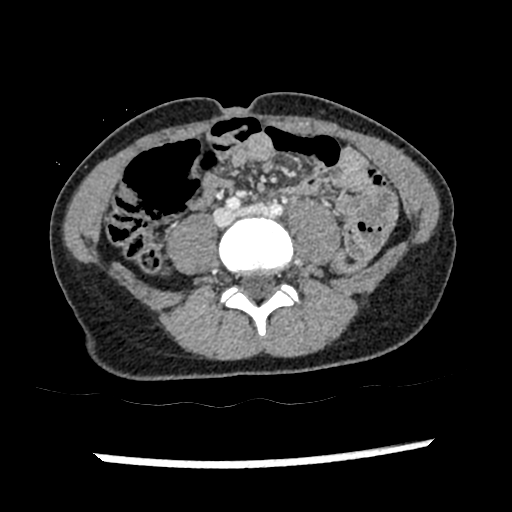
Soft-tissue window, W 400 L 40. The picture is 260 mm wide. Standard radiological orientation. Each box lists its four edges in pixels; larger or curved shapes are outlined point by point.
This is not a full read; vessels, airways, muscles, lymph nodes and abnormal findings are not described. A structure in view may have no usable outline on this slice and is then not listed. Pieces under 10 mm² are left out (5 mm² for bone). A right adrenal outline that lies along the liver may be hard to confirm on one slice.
Pediatric CT, axial slice, girl, 10 years old, contrast-enhanced.
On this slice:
[{"structure": "small intestine", "location": ["outline (272, 124) (295, 133) (329, 134) (340, 146) (356, 149) (389, 181) (397, 197) (397, 219) (388, 239) (371, 259) (354, 259) (347, 251) (339, 214) (343, 194) (340, 186) (331, 181) (325, 182) (319, 186) (317, 195) (276, 192) (309, 177) (311, 166) (299, 155) (277, 151) (269, 171) (264, 171) (255, 160) (236, 167) (228, 158) (213, 173) (235, 182) (221, 186) (206, 209) (190, 207) (205, 190) (204, 179) (197, 168) (206, 150) (205, 135) (218, 139) (245, 127) (252, 136) (256, 136)"]},
{"structure": "large intestine", "location": ["outline (191, 136) (198, 136) (203, 142) (202, 152) (194, 165) (203, 189) (191, 200) (186, 213) (153, 230) (153, 239) (162, 255) (162, 268) (150, 275) (134, 260) (125, 259) (122, 250) (110, 243) (105, 232) (108, 212) (112, 210) (110, 201) (127, 162) (134, 155)", "left=210, top=115, right=261, bottom=137", "outline (339, 249) (345, 250) (345, 261) (347, 263) (365, 262) (367, 265) (363, 269) (348, 275) (334, 274) (330, 269) (330, 265) (334, 254)"]},
{"structure": "skeleton", "location": ["outline (262, 217) (280, 225) (287, 233) (292, 248) (290, 259) (281, 266) (267, 269) (261, 267) (246, 270) (229, 269) (220, 257) (219, 246) (222, 237) (234, 224) (248, 218)", "outline (284, 284) (290, 286) (295, 291) (297, 300) (293, 300) (293, 303) (291, 305) (277, 307) (267, 315) (265, 319) (265, 333) (263, 335) (259, 334) (255, 320) (247, 312) (236, 307) (229, 307) (224, 301) (221, 300) (223, 293) (234, 287) (243, 294) (254, 306) (258, 308) (277, 291) (282, 291) (283, 290) (281, 287)"]},
{"structure": "outer skin contour", "location": ["outline (275, 92) (318, 96) (355, 110) (399, 135) (438, 170) (453, 203) (455, 254) (445, 290) (432, 317) (401, 347) (375, 359) (344, 366) (290, 374) (170, 381) (137, 381) (106, 371) (90, 355) (52, 265) (50, 221) (64, 184) (110, 133) (155, 106) (183, 98) (207, 98) (231, 108) (241, 108)"]}]